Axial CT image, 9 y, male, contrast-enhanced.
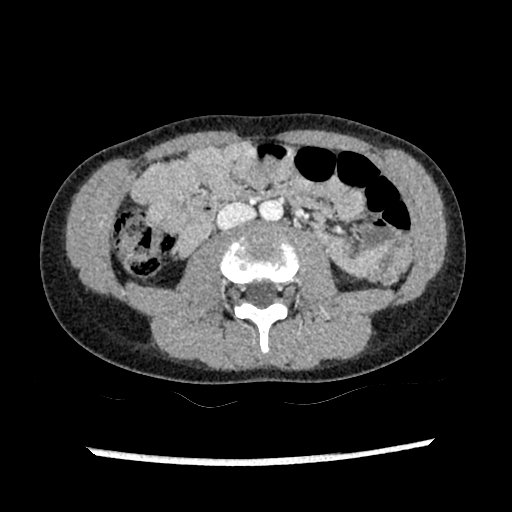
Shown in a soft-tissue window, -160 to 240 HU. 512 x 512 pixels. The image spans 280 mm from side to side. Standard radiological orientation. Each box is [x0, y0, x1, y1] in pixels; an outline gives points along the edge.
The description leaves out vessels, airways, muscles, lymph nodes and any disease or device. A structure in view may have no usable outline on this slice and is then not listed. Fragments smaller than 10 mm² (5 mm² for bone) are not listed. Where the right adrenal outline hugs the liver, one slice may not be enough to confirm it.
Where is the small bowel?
Outline 250,139 352,149 371,158 399,188 409,207 413,230 397,260 372,281 346,271 328,256 310,222 312,211 309,208 295,205 279,195 265,193 222,206 209,236 190,255 181,258 180,234 153,220 147,206 130,197 132,183 153,162 163,162 194,149; area 66.0 cm².
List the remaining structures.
Large bowel: outline 126,201 143,205 147,217 152,222 159,224 167,232 176,233 179,237 175,255 153,276 146,279 139,279 128,274 109,246 112,219; outline 408,248 412,250 412,259 407,272 400,280 392,285 382,285 379,280 380,276 387,269 395,265; area 12.8 cm²
Bone: outline 235,242 238,243 240,247 243,247 243,249 238,248 234,253 234,255 239,259 252,264 259,262 264,264 269,262 273,266 277,264 278,269 280,266 284,266 286,264 283,257 284,250 281,247 282,244 286,244 292,248 292,251 295,254 298,264 297,270 290,280 283,282 275,282 268,277 262,277 259,279 254,278 244,283 234,282 223,274 221,263 224,256; outline 243,303 251,304 258,309 265,309 274,303 280,303 287,310 287,314 284,318 277,319 270,325 268,330 268,350 266,352 263,352 261,349 259,330 256,323 249,318 239,318 235,314 235,307 240,306
Body surface (skin): outline 291,113 336,116 387,132 416,146 441,170 459,206 465,240 461,287 441,326 400,359 357,377 329,382 180,383 124,369 94,355 76,342 55,317 46,298 40,270 44,221 66,178 97,152 172,122 207,115